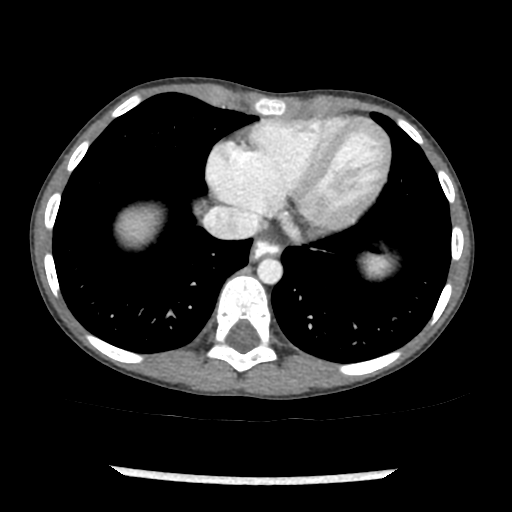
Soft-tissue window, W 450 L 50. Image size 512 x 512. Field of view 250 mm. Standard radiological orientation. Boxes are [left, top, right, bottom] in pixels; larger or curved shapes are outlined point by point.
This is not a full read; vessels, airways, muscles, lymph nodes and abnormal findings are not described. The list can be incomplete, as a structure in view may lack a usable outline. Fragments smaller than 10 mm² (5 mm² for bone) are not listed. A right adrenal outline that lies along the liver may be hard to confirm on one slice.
Transverse CT slice, male, 6 years old, contrast-enhanced.
On this slice:
- Right lung: outline 171,92 190,96 213,108 252,117 251,121 221,136 210,147 203,166 203,191 190,193 184,198 185,209 193,218 191,227 201,228 224,242 248,240 250,243 247,262 225,277 209,316 191,339 170,349 135,351 93,333 68,306 54,260 54,225 72,173 106,128 149,98 with a hole 152,190 167,194 176,201 178,210 170,229 175,233 145,256 125,259 111,247 107,223 118,205 139,193 with a hole 169,305 178,318 169,318 163,323 161,320
- Liver: [116, 205, 162, 247]; [194, 201, 208, 218]
- Heart: outline 328,115 367,118 384,130 390,142 390,162 385,181 369,207 354,222 315,239 287,240 244,225 217,204 208,188 206,166 212,149 221,139 236,130 264,121
- Spinal canal: [228, 322, 257, 351]
- Esophagus: [251, 238, 282, 261]
- Stomach: [356, 242, 401, 282]
- Skeleton: [44, 194, 59, 228]; [44, 254, 58, 295]; [67, 142, 87, 170]; outline 88,336 92,336 112,346 135,354 139,356 141,359 138,362 132,363 122,362 111,358 96,348 89,341 87,337; [112, 96, 139, 116]; outline 239,276 252,277 264,291 269,313 266,346 275,354 274,359 261,361 241,371 225,360 208,355 217,345 224,345 245,354 262,343 257,330 247,318 239,318 230,327 222,341 216,338 220,297 225,286; [256, 99, 285, 114]; outline 395,352 398,352 399,355 392,362 366,374 350,375 345,374 340,369 342,366 372,360; [399, 120, 422, 143]; [432, 284, 451, 323]; [438, 171, 454, 202]; [452, 227, 463, 259]
- Outer skin contour: outline 181,78 219,79 274,92 360,92 391,104 423,128 445,157 463,194 472,228 473,261 467,288 457,309 419,354 377,379 334,393 297,399 202,395 163,387 122,373 88,353 64,330 44,300 32,264 30,225 38,195 65,149 109,104 134,88